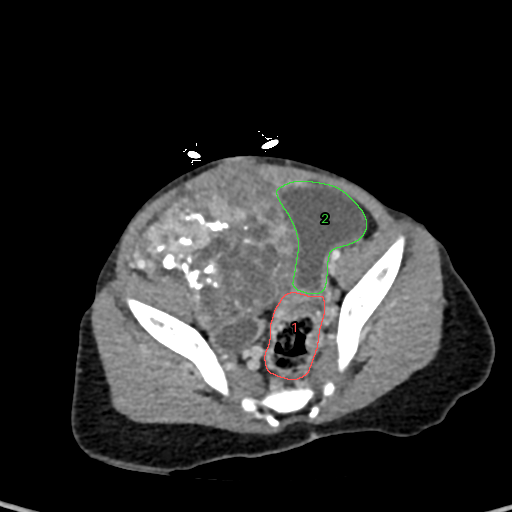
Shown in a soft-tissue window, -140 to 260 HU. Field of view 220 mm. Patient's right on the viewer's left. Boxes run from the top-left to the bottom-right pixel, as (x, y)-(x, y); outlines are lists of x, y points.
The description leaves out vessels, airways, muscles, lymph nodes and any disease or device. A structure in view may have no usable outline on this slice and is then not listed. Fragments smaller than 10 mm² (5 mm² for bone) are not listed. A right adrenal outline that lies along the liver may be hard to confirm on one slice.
CT, axial slice, 2 y, female, contrast given.
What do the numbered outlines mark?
1: large intestine
2: urinary bladder
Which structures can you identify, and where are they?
Large intestine: outline (290, 292) (322, 296) (324, 300) (324, 314) (315, 354) (308, 372) (297, 379) (287, 379) (270, 373) (264, 360) (274, 310) (281, 298)
Urinary bladder: outline (293, 181) (319, 182) (339, 188) (358, 205) (366, 219) (366, 229) (358, 240) (329, 253) (326, 283) (319, 293) (300, 291) (292, 284) (298, 239) (276, 190)
Bones: outline (130, 299) (164, 312) (193, 328) (215, 355) (224, 374) (227, 393) (224, 394) (212, 387) (191, 360) (152, 336) (131, 310) (128, 303); (242, 399)-(255, 411); (262, 389)-(312, 412); (324, 383)-(333, 395); outline (401, 237) (403, 239) (401, 259) (394, 280) (363, 324) (356, 350) (341, 370) (338, 363) (339, 351) (336, 337) (342, 304) (374, 264)
Skin surface: outline (258, 154) (288, 158) (338, 174) (426, 228) (446, 251) (489, 325) (494, 354) (487, 376) (437, 423) (410, 435) (346, 433) (270, 455) (227, 459) (172, 473) (135, 471) (91, 457) (79, 445) (72, 429) (72, 393) (80, 325) (108, 256) (134, 214) (166, 184) (205, 162)